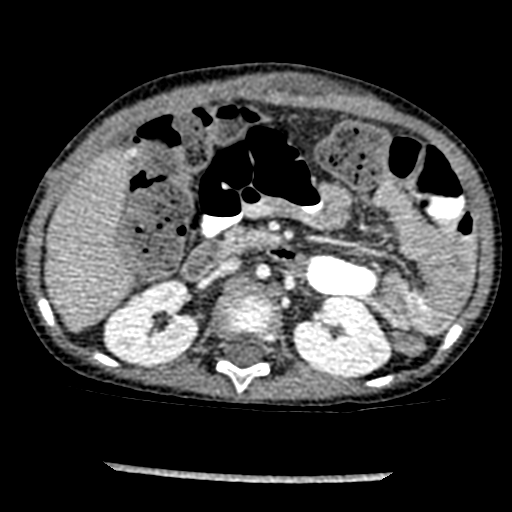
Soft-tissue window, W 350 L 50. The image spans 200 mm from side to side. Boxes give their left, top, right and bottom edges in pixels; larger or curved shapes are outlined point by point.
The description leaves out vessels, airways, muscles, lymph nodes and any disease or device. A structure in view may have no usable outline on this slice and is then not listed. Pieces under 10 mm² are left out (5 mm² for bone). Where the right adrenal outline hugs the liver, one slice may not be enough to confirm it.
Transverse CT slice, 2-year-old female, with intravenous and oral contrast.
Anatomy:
Liver: outline (110, 148) (122, 152) (127, 160) (111, 238) (131, 279) (122, 296) (108, 310) (84, 327) (71, 329) (55, 310) (46, 290) (44, 266) (48, 227) (56, 206) (76, 177) (95, 157)
Right kidney: outline (172, 281) (185, 286) (187, 298) (178, 310) (168, 316) (170, 318) (188, 312) (197, 316) (199, 321) (199, 330) (190, 344) (176, 357) (156, 365) (130, 363) (113, 354) (104, 340) (108, 318) (137, 293)
Large intestine: outline (236, 102) (257, 108) (267, 118) (250, 125) (229, 142) (214, 147) (212, 155) (192, 178) (193, 214) (176, 270) (158, 279) (141, 279) (128, 265) (115, 236) (135, 158) (126, 132) (152, 116) (190, 106); outline (343, 120) (365, 122) (387, 132) (381, 177) (378, 183) (366, 193) (359, 193) (344, 185) (321, 168) (314, 157) (314, 147) (318, 140); outline (396, 329) (419, 335) (423, 339) (425, 344) (423, 349) (417, 355) (409, 355) (397, 351) (393, 347) (390, 338) (390, 333)
Duodenum: outline (207, 240) (212, 240) (217, 246) (230, 245) (232, 246) (232, 249) (228, 252) (221, 251) (206, 271) (197, 280) (191, 281) (185, 279) (180, 274) (182, 264) (194, 247) (201, 242); outline (271, 244) (283, 244) (301, 251) (305, 255) (304, 263) (297, 269) (290, 269) (274, 261) (262, 251) (262, 249) (265, 246)
Small intestine: outline (261, 124) (274, 125) (285, 131) (321, 178) (351, 193) (351, 214) (341, 228) (323, 231) (290, 219) (259, 217) (239, 219) (216, 233) (203, 234) (197, 198) (200, 175) (221, 150); outline (394, 133) (427, 140) (444, 152) (461, 179) (475, 223) (476, 267) (471, 292) (455, 319) (436, 335) (386, 319) (357, 293) (324, 293) (304, 279) (311, 255) (319, 253) (369, 268) (378, 279) (387, 272) (393, 272) (420, 293) (426, 291) (426, 281) (420, 268) (400, 252) (391, 219) (381, 209) (362, 201) (384, 179) (388, 145)
Spinal canal: outline (240, 333) (252, 334) (259, 339) (265, 347) (265, 352) (259, 359) (248, 365) (243, 366) (239, 366) (233, 363) (227, 358) (223, 350) (224, 343) (230, 337)
Pancreas: outline (234, 226) (243, 226) (276, 234) (279, 237) (279, 240) (263, 242) (251, 246) (240, 245) (228, 240) (225, 235) (227, 230)
Left kidney: outline (331, 296) (349, 296) (365, 305) (390, 345) (391, 355) (383, 365) (360, 376) (341, 377) (318, 369) (300, 356) (293, 339) (294, 327) (301, 321) (313, 320) (320, 313) (323, 301)
Bones: left=38, top=298, right=53, bottom=324; left=95, top=353, right=116, bottom=365; outline (220, 361) (227, 361) (240, 369) (249, 368) (258, 363) (265, 363) (268, 365) (269, 371) (264, 375) (253, 375) (245, 387) (241, 391) (238, 391) (234, 380) (227, 373) (219, 371) (216, 368); left=367, top=376, right=391, bottom=386; left=443, top=324, right=461, bottom=348
Skin surface: outline (242, 62) (305, 64) (390, 90) (416, 104) (448, 128) (481, 167) (493, 192) (501, 226) (499, 285) (491, 310) (477, 336) (463, 354) (426, 387) (381, 403) (331, 407) (236, 405) (182, 399) (116, 387) (79, 375) (56, 359) (34, 332) (16, 285) (16, 246) (28, 205) (52, 161) (95, 115) (125, 92) (174, 72)